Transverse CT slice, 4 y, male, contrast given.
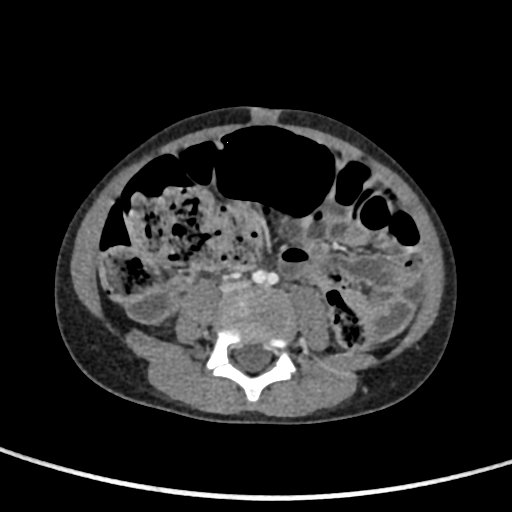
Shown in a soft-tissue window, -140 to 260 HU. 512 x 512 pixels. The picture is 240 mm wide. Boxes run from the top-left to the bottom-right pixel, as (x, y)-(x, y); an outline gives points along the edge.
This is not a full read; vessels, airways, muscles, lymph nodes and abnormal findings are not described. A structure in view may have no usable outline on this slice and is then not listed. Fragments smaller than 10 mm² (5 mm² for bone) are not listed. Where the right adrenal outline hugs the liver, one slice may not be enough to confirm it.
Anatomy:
The large bowel is at outline (259, 124) (289, 128) (328, 145) (336, 159) (335, 180) (330, 192) (304, 219) (253, 204) (263, 232) (264, 250) (260, 263) (251, 270) (184, 270) (157, 263) (166, 279) (178, 276) (185, 283) (179, 305) (164, 321) (155, 325) (131, 319) (124, 308) (105, 292) (97, 266) (99, 233) (110, 207) (121, 198) (124, 184) (141, 165) (158, 154) (174, 152) (198, 140); outline (312, 272) (318, 273) (326, 278) (345, 296) (362, 317) (369, 334) (369, 342) (366, 346) (358, 349) (351, 349) (343, 347) (338, 343) (328, 315) (328, 306) (320, 287) (316, 284) (308, 283) (303, 277) (305, 274). Small bowel: outline (337, 149) (362, 160) (390, 184) (421, 231) (427, 266) (425, 290) (407, 325) (395, 336) (378, 343) (372, 342) (365, 319) (350, 299) (321, 272) (306, 271) (294, 278) (279, 272) (278, 257) (289, 244) (258, 208) (268, 208) (299, 221) (311, 217) (334, 188) (339, 168). Bone at outline (228, 331) (237, 334) (239, 338) (238, 341) (230, 343) (226, 347) (228, 363) (234, 368) (248, 378) (257, 378) (271, 370) (284, 353) (294, 367) (289, 378) (267, 384) (260, 391) (257, 399) (252, 401) (248, 399) (245, 390) (237, 382) (228, 377) (214, 375) (213, 369) (209, 368) (207, 363) (216, 346) (219, 337) (218, 334) (220, 332); (272, 340)-(284, 346). Body surface (skin): outline (230, 107) (308, 111) (353, 128) (391, 156) (417, 183) (437, 212) (451, 243) (456, 266) (453, 324) (445, 349) (432, 372) (420, 386) (398, 402) (371, 413) (326, 423) (254, 425) (203, 421) (119, 397) (91, 380) (70, 355) (57, 322) (54, 279) (60, 246) (78, 207) (115, 164) (159, 131) (190, 116).